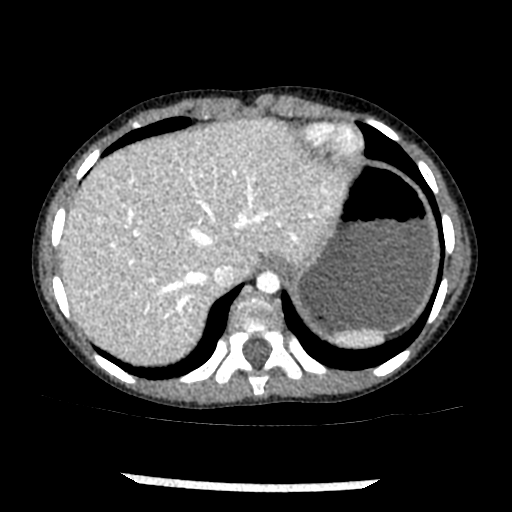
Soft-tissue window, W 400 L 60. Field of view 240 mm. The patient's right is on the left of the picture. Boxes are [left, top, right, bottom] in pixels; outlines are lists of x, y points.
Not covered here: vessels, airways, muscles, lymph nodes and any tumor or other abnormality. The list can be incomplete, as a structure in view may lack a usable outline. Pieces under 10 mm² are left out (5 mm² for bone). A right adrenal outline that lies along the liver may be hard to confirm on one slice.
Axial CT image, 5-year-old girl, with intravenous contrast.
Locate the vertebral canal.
At [242, 338, 270, 364].
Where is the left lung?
Outline 284,293 288,296 301,321 314,335 334,347 345,350 374,348 394,340 408,331 428,307 428,311 417,336 392,357 371,367 340,369 315,359 302,346 286,323 282,308; outline 360,123 371,126 395,142 413,161 433,195 437,207 439,223 427,196 413,179 394,165 366,155 364,135 359,127; area 10.3 cm².
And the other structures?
- Right lung: outline 168,118 185,118 189,122 184,127 173,129 171,131 156,133 154,135 148,135 146,137 142,137 140,139 136,139 134,141 126,143 113,150 110,149 115,142 129,132 149,126 162,120 166,120; outline 235,288 238,288 238,291 229,304 225,326 217,338 211,354 201,364 180,375 172,374 170,377 159,377 155,379 136,374 126,367 144,368 147,370 154,370 157,368 165,369 186,360 198,347 203,338 208,323 208,316 214,304; area 6.0 cm²
- Heart: outline 308,121 340,121 353,125 358,130 363,145 362,153 357,161 345,169 335,170 325,167 310,158 296,144 292,136 293,129 298,124; area 6.0 cm²
- Esophagus: [260, 254, 284, 269]
- Liver: outline 254,119 288,124 292,142 309,160 331,172 349,171 331,223 320,243 300,266 276,253 261,253 246,276 214,296 195,343 177,359 162,364 139,364 106,350 79,324 62,278 63,235 70,209 82,184 100,162 128,146 202,126; area 99.3 cm²
- Spleen: [330, 333, 384, 348]; area 1.3 cm²
- Stomach: outline 361,163 392,168 418,189 435,229 435,271 423,305 403,326 390,332 354,332 325,338 313,330 302,313 294,294 295,281 328,233 350,172; area 39.0 cm²
- Bone: [51, 208, 65, 246]; [52, 276, 69, 317]; [76, 150, 98, 179]; outline 96,355 117,366 129,375 134,381 132,383 128,383 112,375 96,361; outline 221,340 225,343 227,351 211,374 205,379 194,382 188,383 181,381 181,378 199,368 212,356 218,342; outline 247,318 252,319 254,322 257,320 265,327 266,331 276,331 281,335 284,349 301,372 299,378 295,379 288,376 287,372 280,365 275,365 267,369 264,367 270,356 272,347 260,330 254,330 242,344 243,356 251,369 246,370 237,368 232,372 226,382 219,383 216,380 215,376 218,369 230,353 229,338 237,332 246,331 244,324; [238, 298, 269, 308]; [249, 376, 267, 394]; outline 293,338 298,342 301,348 308,356 325,369 323,373 318,374 310,372 303,367 290,350 289,343; [368, 120, 398, 139]; [374, 351, 409, 376]; [419, 161, 438, 192]; [429, 279, 447, 322]; [442, 214, 454, 252]
- Body surface (skin): outline 274,86 322,88 356,96 401,121 431,148 455,182 475,233 477,264 465,303 444,335 409,369 373,391 343,401 193,410 161,405 115,387 68,349 50,323 36,291 32,243 38,215 52,184 85,142 142,102 188,90 247,90